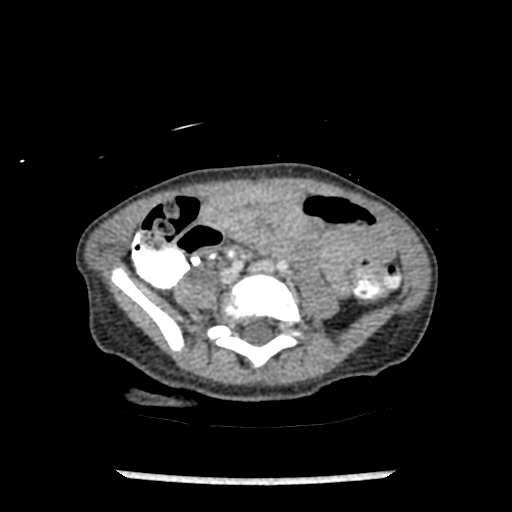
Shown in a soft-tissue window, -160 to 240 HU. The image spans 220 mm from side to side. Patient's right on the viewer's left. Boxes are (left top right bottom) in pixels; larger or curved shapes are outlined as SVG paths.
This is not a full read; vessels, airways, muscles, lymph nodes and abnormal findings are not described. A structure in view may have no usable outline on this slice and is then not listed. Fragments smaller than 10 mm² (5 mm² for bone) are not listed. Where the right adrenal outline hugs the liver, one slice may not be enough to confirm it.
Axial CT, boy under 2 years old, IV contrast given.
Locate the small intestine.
Outline M259 183L273 186L316 185L365 200L386 221L395 243L396 258L358 255L348 270L351 293L345 296L334 291L319 263L298 270L286 259L274 260L226 233L220 246L236 252L234 264L219 272L193 269L186 255L170 244L200 218L204 198L211 194H230Z.
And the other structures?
- Large intestine: outline M180 193L199 195L202 199V208L198 218L164 248L180 252L188 262V271L171 287L160 288L150 284L137 273L132 260L131 244L138 223L145 212L159 200Z; (350 257 400 302)
- Bones: outline M118 268L123 270L133 284L154 305L174 321L180 331L183 341V345L180 349H172L159 326L150 315L113 282V271Z; outline M220 325L227 327L232 337H237L256 347L263 346L280 335H289L296 342L292 346L280 349L261 365L256 366L247 356L233 349L218 345L216 343L217 339H212L208 335V332L211 329L215 326Z; (226 275 299 322)
- Skin surface: outline M266 163H301L330 171L392 204L417 226L432 249L437 267L436 294L427 327L412 352L395 365L377 373L339 381L304 397L261 402L157 397L132 367L104 350L94 339L89 325L86 290L77 263L79 242L87 228L106 211L166 180L201 169Z